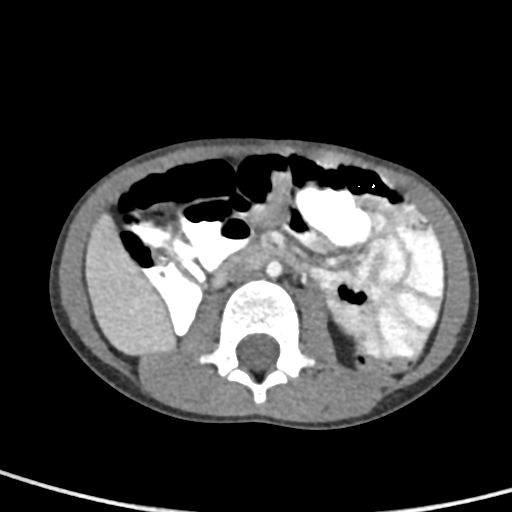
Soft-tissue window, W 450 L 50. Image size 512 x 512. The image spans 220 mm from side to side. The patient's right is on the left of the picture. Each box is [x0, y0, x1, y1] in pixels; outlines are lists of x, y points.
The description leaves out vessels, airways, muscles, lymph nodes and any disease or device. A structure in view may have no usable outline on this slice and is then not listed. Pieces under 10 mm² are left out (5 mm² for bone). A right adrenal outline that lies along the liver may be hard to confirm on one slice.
Transverse CT slice, 5-year-old boy, with contrast.
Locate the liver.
Outline 104,215 113,222 121,251 165,306 175,339 175,346 170,351 141,355 123,353 108,340 96,319 85,264 92,230.
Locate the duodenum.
Outline 253,245 262,245 272,249 279,248 285,250 293,254 300,262 307,263 308,268 305,270 293,269 280,257 269,254 261,249 256,249 229,270 227,281 222,287 217,289 213,288 210,283 219,268 235,254.
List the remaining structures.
- Large intestine: outline 208,158 226,159 232,163 235,178 233,193 182,204 162,203 134,211 122,212 116,208 118,196 139,177 177,164; outline 142,224 156,224 168,230 168,246 172,256 203,291 203,300 197,315 189,330 182,336 176,335 168,308 161,295 120,243 118,232 122,228; [355, 353, 413, 374]
- Small intestine: outline 268,151 297,151 319,160 371,167 383,174 431,222 442,251 444,289 439,314 416,359 373,357 356,351 354,340 342,334 334,323 320,288 308,271 311,267 348,267 359,255 355,247 335,255 321,256 282,229 259,227 246,245 213,272 206,287 176,259 168,227 154,222 118,225 119,213 232,196 237,191 238,160 250,153
- Pancreas: [248, 251, 266, 269]
- Skeleton: outline 259,280 279,286 289,296 298,322 299,352 313,360 313,364 301,367 295,377 287,374 284,383 268,387 265,399 257,403 249,386 229,380 228,374 223,376 219,373 215,363 201,362 200,358 218,348 224,310 233,293 245,284 with a hole 255,332 273,336 280,345 276,364 278,369 260,385 235,368 238,363 235,354 237,343 245,335
- Outer skin contour: outline 219,137 312,141 342,146 404,166 425,178 446,198 458,215 471,245 478,279 478,308 473,331 463,353 440,381 410,403 371,421 335,429 301,429 263,423 199,422 173,417 127,397 79,357 60,330 50,302 52,257 72,208 99,179 142,154 180,142